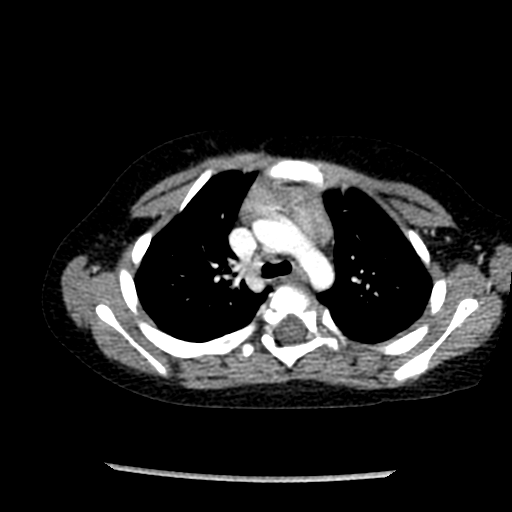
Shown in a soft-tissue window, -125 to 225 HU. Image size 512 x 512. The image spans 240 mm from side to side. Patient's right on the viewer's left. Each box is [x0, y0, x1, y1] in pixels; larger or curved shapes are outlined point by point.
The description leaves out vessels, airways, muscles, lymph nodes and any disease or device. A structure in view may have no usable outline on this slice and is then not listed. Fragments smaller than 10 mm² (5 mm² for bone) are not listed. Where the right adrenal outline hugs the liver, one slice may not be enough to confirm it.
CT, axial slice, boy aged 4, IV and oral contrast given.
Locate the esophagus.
At [273, 270, 307, 286].
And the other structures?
Spinal canal: outline 288,319 297,319 304,328 303,336 297,342 292,344 283,343 280,341 278,337 278,330 280,325 285,320
Right lung: outline 227,172 237,172 249,179 225,234 230,252 224,255 223,263 219,263 208,257 202,241 203,259 215,271 211,278 213,284 223,281 230,292 240,291 244,286 252,294 262,295 262,300 251,318 236,329 227,328 201,341 184,339 161,327 146,310 138,294 136,278 152,241 213,178
Left lung: outline 351,189 368,197 395,224 431,282 429,296 420,315 405,328 376,342 347,335 319,297 336,280 335,231 326,206 326,195 338,192 343,196
Thymus: outline 258,187 299,187 319,196 331,223 328,243 326,245 319,243 280,207 262,208 249,221 242,223 239,218 239,210 244,201
Bones: outline 100,304 107,306 118,324 127,335 164,368 165,371 163,373 160,372 121,332 100,318 96,312 96,308; outline 122,270 125,270 130,275 134,285 136,295 134,312 128,306 122,294 120,285 120,274; [132, 233, 151, 262]; outline 142,323 177,340 198,344 209,342 249,326 251,326 252,329 243,340 225,353 204,353 191,357 180,357 163,350 152,342 142,331 140,327 140,324; outline 207,171 210,171 210,174 206,181 185,205 182,208 180,208 182,202 191,187; [243, 344, 252, 356]; outline 265,334 269,335 272,338 273,343 277,348 292,347 306,344 318,336 321,338 334,339 336,341 337,347 334,348 327,343 323,343 299,356 290,365 288,365 274,355 263,343 262,337; outline 281,287 289,287 303,295 307,300 307,304 303,311 315,312 316,330 314,332 311,331 303,320 294,313 287,313 275,324 271,324 265,319 264,314 266,310 269,309 273,312 276,311 270,306 273,297 271,294 274,294; outline 283,161 300,161 315,166 322,176 321,183 320,184 306,179 297,180 287,177 275,177 271,175 271,169; [322, 310, 336, 332]; outline 424,326 427,328 427,330 422,338 407,351 399,354 392,354 386,352 385,348 387,346; outline 469,298 474,299 477,302 477,307 466,316 460,324 456,326 439,344 430,356 426,368 419,373 410,375 402,379 396,378 394,375 398,369 417,355 427,350 444,334 460,302; [409, 231, 429, 261]; [431, 280, 445, 312]
Skin surface: outline 229,128 286,134 358,135 392,142 436,164 474,198 510,221 510,302 487,363 470,386 430,399 349,409 260,411 181,407 148,399 115,385 87,367 59,342 43,314 42,286 50,260 63,238 118,176 144,153 179,136